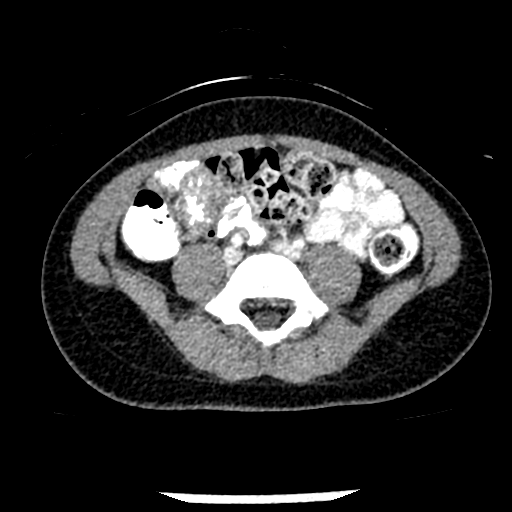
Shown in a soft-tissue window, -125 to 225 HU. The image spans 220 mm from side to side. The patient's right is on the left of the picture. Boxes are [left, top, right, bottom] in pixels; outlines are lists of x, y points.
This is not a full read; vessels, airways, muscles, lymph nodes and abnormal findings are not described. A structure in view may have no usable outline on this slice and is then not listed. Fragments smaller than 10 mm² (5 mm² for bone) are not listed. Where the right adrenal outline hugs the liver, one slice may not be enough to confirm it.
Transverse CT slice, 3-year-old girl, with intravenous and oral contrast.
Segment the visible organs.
The small intestine is at outline 196,158 201,160 205,169 226,192 243,196 256,220 271,231 262,247 249,248 246,244 248,233 241,228 220,241 184,240 166,196 145,182 163,166; outline 350,167 363,168 382,180 388,189 398,194 405,211 403,220 382,227 369,236 364,246 368,259 366,262 361,262 347,248 332,241 309,244 302,231 302,227 314,214 316,203 338,184 340,171. Large intestine: outline 139,186 152,188 164,196 179,228 181,247 176,256 166,261 157,263 141,261 130,254 120,238 119,228 122,214 131,195; outline 257,144 272,145 282,156 291,148 307,150 336,166 337,182 315,202 313,212 304,224 290,229 265,226 254,214 247,197 223,188 202,161 207,156; outline 404,221 409,222 415,228 420,238 419,249 406,266 392,275 385,276 372,264 366,250 366,245 376,232. The skeleton is at outline 264,253 287,258 294,264 311,292 327,307 323,314 314,316 307,326 295,327 285,337 269,345 265,345 245,326 239,323 225,324 205,308 226,288 232,275 244,261 253,255 with a hole 264,296 295,301 295,312 273,331 258,331 238,307 244,298. The outer skin contour is at outline 239,95 308,98 336,106 369,122 439,181 465,209 487,255 491,278 490,303 474,343 440,377 412,393 373,404 297,411 166,412 127,405 103,395 83,380 64,358 50,332 41,293 44,253 62,209 92,174 161,122 197,104.